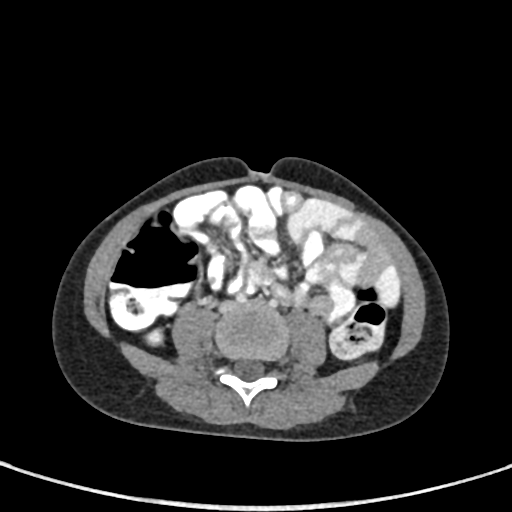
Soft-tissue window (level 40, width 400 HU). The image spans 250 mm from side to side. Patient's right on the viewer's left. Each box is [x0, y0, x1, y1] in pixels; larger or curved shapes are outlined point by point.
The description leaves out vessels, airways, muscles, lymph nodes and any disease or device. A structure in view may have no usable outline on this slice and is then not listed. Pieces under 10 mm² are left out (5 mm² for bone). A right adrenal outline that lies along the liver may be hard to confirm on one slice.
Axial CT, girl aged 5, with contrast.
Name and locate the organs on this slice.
Large intestine at outline 163,207 171,211 178,234 190,236 197,242 202,259 197,282 190,294 169,317 160,315 150,326 151,329 161,326 165,338 163,347 151,348 143,339 143,331 125,331 116,324 108,306 107,292 110,273 122,245 150,213; outline 361,285 373,285 378,294 378,301 388,311 382,342 378,349 349,359 340,359 330,350 328,333 333,326 349,315 355,308 357,303 356,289. The small intestine is at outline 242,185 255,185 264,191 276,186 286,191 299,191 308,199 333,202 365,221 384,243 395,266 401,285 397,304 391,308 385,306 373,283 358,284 354,289 355,305 352,310 328,326 316,315 307,314 299,307 285,306 260,289 250,295 242,291 214,292 207,279 210,253 193,235 178,231 173,210 179,201 194,194 221,189 232,196. Bones: outline 223,374 229,374 244,382 253,382 261,378 274,378 276,383 273,387 267,387 260,390 253,396 248,403 246,403 231,386 222,382 220,378. Skin surface at outline 224,157 256,168 266,168 288,158 306,159 330,168 382,206 426,253 445,294 449,343 445,366 435,389 412,415 381,431 327,441 223,437 121,421 93,407 67,381 54,351 52,315 60,281 79,244 113,211 162,178 195,162.